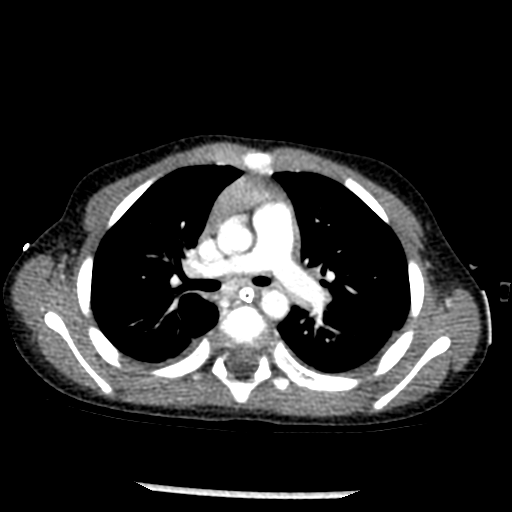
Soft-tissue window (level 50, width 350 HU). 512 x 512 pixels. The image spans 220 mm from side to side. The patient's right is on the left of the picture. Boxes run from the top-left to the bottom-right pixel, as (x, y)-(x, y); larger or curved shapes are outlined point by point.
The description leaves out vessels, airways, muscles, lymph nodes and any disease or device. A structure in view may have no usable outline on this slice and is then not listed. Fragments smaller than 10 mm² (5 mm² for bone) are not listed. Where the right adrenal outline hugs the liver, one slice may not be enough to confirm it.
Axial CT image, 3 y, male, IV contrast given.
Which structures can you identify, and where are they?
- Spinal canal: outline (238, 347) (249, 348) (255, 354) (256, 357) (257, 361) (255, 369) (247, 375) (240, 376) (232, 373) (227, 364) (228, 355) (231, 351)
- Right lung: outline (194, 166) (230, 166) (239, 174) (213, 200) (193, 246) (189, 247) (184, 238) (186, 221) (179, 222) (177, 241) (180, 255) (177, 263) (173, 253) (144, 254) (146, 258) (161, 260) (175, 269) (167, 280) (172, 292) (165, 294) (171, 301) (144, 332) (156, 331) (172, 313) (181, 321) (180, 300) (188, 294) (213, 305) (217, 319) (198, 335) (189, 334) (178, 326) (175, 335) (187, 341) (183, 347) (176, 352) (169, 349) (160, 359) (140, 359) (115, 345) (96, 318) (92, 307) (94, 261) (105, 236) (146, 191) (169, 174)
- Left lung: outline (281, 172) (317, 174) (341, 185) (390, 229) (403, 252) (409, 286) (407, 313) (402, 323) (389, 331) (374, 353) (354, 365) (338, 364) (320, 354) (309, 361) (299, 355) (280, 332) (280, 325) (296, 310) (303, 313) (298, 319) (300, 325) (311, 322) (301, 332) (304, 336) (311, 335) (315, 340) (320, 333) (326, 344) (335, 344) (343, 334) (327, 321) (327, 316) (335, 314) (330, 305) (334, 300) (331, 286) (336, 273) (322, 261) (312, 264) (308, 256) (302, 256) (302, 232) (294, 204) (275, 177)
- Thymus: outline (247, 175) (258, 175) (269, 179) (286, 195) (289, 201) (273, 199) (261, 201) (246, 209) (230, 214) (211, 234) (203, 236) (219, 196) (234, 181)
- Esophagus: (230, 283)-(258, 304)
- Bones: outline (48, 312) (53, 312) (56, 314) (64, 323) (69, 336) (80, 355) (96, 374) (110, 387) (110, 390) (108, 392) (104, 391) (86, 371) (64, 338) (57, 331) (48, 326) (44, 320) (44, 317); outline (88, 258) (91, 260) (90, 291) (88, 311) (84, 313) (78, 300) (77, 279) (83, 263); outline (90, 328) (95, 328) (98, 330) (116, 350) (117, 361) (119, 364) (118, 366) (106, 361) (95, 348) (89, 335); outline (148, 181) (150, 181) (150, 183) (143, 192) (112, 224) (109, 224) (110, 218) (119, 204) (134, 190); outline (204, 339) (208, 343) (209, 351) (205, 359) (195, 369) (175, 377) (161, 376) (154, 373) (157, 370) (173, 365) (188, 357) (195, 351); outline (263, 357) (265, 357) (267, 360) (270, 375) (267, 378) (259, 381) (250, 390) (244, 401) (238, 401) (230, 388) (212, 371) (216, 360) (218, 358) (221, 358) (226, 371) (225, 378) (227, 380) (230, 382) (239, 382) (245, 384) (253, 383) (255, 380) (254, 374) (259, 367) (260, 360); outline (243, 306) (253, 308) (261, 317) (265, 324) (263, 329) (255, 337) (253, 337) (250, 342) (237, 341) (221, 327) (222, 323) (233, 310); (244, 153)-(271, 173); outline (279, 343) (283, 345) (290, 356) (297, 363) (306, 369) (322, 375) (349, 378) (356, 381) (355, 385) (349, 389) (336, 391) (316, 390) (299, 385) (288, 376) (275, 360) (274, 351); (275, 380)-(286, 389); outline (348, 179) (354, 181) (362, 187) (380, 205) (387, 217) (386, 221) (346, 185) (346, 181); outline (442, 336) (445, 336) (449, 339) (450, 343) (448, 347) (441, 353) (430, 358) (392, 398) (380, 408) (376, 408) (374, 406) (375, 403) (399, 384) (412, 370) (428, 348); outline (409, 331) (412, 332) (412, 337) (403, 355) (388, 370) (383, 373) (376, 374) (384, 354) (403, 334); outline (411, 262) (418, 267) (423, 280) (424, 288) (422, 304) (418, 313) (415, 316) (412, 313) (411, 288) (409, 280) (409, 265)
- Skin surface: outline (214, 134) (284, 140) (352, 152) (379, 160) (405, 177) (422, 196) (448, 242) (487, 298) (490, 340) (481, 364) (469, 380) (445, 401) (420, 415) (390, 423) (351, 427) (279, 426) (145, 416) (75, 400) (44, 381) (20, 352) (1, 302) (1, 282) (18, 256) (59, 216) (76, 186) (94, 169) (181, 138)